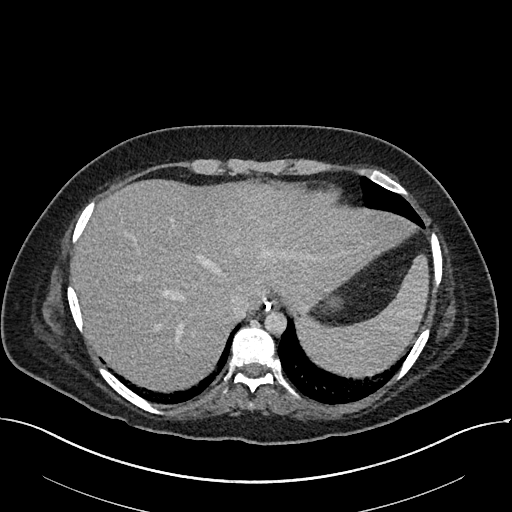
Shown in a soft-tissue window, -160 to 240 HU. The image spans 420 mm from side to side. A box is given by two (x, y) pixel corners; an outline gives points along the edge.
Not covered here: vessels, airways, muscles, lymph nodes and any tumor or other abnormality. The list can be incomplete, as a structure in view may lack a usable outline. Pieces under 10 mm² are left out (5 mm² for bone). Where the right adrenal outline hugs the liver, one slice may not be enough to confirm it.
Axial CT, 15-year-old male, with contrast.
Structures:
[{"structure": "spinal canal", "location": ["outline (251, 363) (257, 363) (261, 366) (261, 372) (255, 377) (248, 376) (244, 370) (244, 368)"]},
{"structure": "right lung", "location": ["(177, 393)-(187, 400)", "(202, 381)-(207, 386)", "(219, 351)-(226, 364)"]},
{"structure": "left lung", "location": ["outline (290, 322) (295, 330) (297, 342) (305, 356) (316, 368) (345, 379) (350, 389) (352, 383) (355, 386) (367, 385) (374, 389) (359, 399) (351, 399) (343, 394) (336, 403) (325, 403) (304, 394) (286, 374) (278, 354) (280, 340)", "outline (363, 177) (390, 192) (398, 194) (414, 210) (420, 218) (421, 223) (418, 224) (407, 217) (395, 213) (393, 211) (368, 207) (364, 201) (364, 195) (360, 183)"]},
{"structure": "heart", "location": ["outline (313, 190) (341, 190) (343, 192) (337, 203) (333, 205) (322, 205) (314, 202) (311, 199) (310, 192)"]},
{"structure": "esophagus", "location": ["outline (268, 298) (278, 300) (280, 304) (280, 309) (273, 310) (265, 315) (262, 312) (265, 309) (264, 301)"]},
{"structure": "liver", "location": ["outline (145, 180) (166, 180) (192, 187) (253, 181) (291, 182) (300, 184) (309, 201) (317, 206) (379, 210) (413, 223) (415, 230) (372, 258) (303, 313) (273, 288) (266, 291) (257, 309) (250, 311) (245, 294) (233, 290) (227, 304) (238, 319) (230, 327) (210, 372) (186, 387) (157, 391) (124, 376) (93, 348) (72, 284) (74, 250) (95, 207) (123, 188)"]},
{"structure": "spleen", "location": ["outline (418, 255) (427, 258) (427, 300) (413, 336) (394, 362) (371, 375) (345, 376) (322, 368) (307, 355) (298, 338) (297, 315) (308, 315) (330, 327) (368, 320) (395, 298)"]},
{"structure": "stomach", "location": ["outline (330, 294) (341, 296) (344, 299) (345, 304) (343, 309) (333, 314) (320, 314) (314, 312) (312, 310) (313, 308)"]},
{"structure": "bones", "location": ["outline (68, 288) (71, 288) (74, 291) (78, 301) (82, 320) (81, 329) (76, 325) (76, 322) (70, 309) (68, 300)", "outline (92, 203) (92, 212) (82, 232) (74, 241) (73, 235) (76, 224) (82, 212) (87, 206)", "outline (102, 369) (112, 375) (125, 387) (144, 400) (158, 412) (155, 413) (148, 411) (131, 402) (116, 391) (102, 375) (100, 371)", "outline (253, 327) (264, 331) (271, 338) (273, 343) (273, 353) (271, 358) (279, 362) (279, 372) (267, 364) (258, 361) (250, 361) (239, 366) (235, 364) (231, 366) (232, 358) (234, 355) (233, 343) (236, 335) (243, 329)", "outline (239, 373) (244, 377) (252, 379) (263, 378) (266, 374) (269, 373) (272, 376) (273, 382) (261, 383) (252, 391) (246, 383) (242, 381) (234, 381) (234, 378)", "outline (276, 375) (280, 375) (286, 384) (294, 392) (292, 393) (282, 384)", "outline (375, 171) (387, 176) (394, 181) (404, 190) (405, 193) (388, 189) (373, 180) (371, 176)", "outline (426, 330) (428, 332) (428, 336) (423, 347) (407, 371) (403, 375) (399, 376) (404, 362) (417, 339)", "outline (433, 234) (437, 239) (441, 254) (441, 277) (438, 283) (436, 282) (435, 277) (434, 258) (431, 244)"]},
{"structure": "skin surface", "location": ["outline (202, 124) (305, 124) (343, 128) (384, 140) (424, 166) (445, 189) (463, 217) (491, 279) (499, 330) (493, 354) (485, 368) (454, 393) (381, 427) (287, 445) (256, 445) (233, 439) (200, 441) (143, 431) (96, 413) (21, 371) (1, 347) (1, 296) (14, 261) (40, 215) (81, 168) (113, 146) (155, 130)"]}]